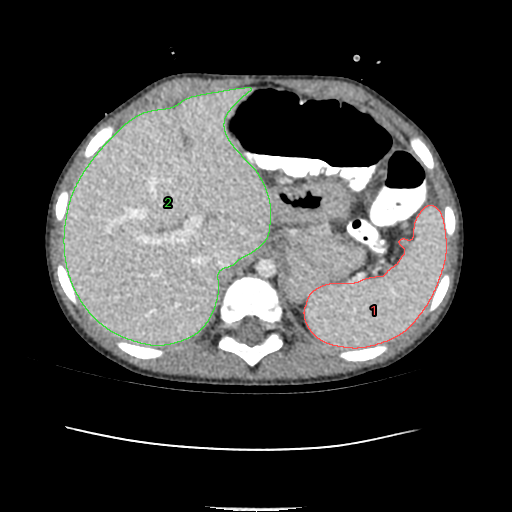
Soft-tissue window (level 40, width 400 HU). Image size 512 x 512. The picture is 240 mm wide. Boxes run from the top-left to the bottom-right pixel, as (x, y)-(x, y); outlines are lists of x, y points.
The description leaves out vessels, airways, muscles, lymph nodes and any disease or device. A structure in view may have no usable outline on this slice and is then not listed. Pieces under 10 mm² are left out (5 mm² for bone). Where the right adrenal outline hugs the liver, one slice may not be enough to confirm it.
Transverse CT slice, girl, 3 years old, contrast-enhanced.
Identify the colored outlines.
1: spleen
2: liver
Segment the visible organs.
| Structure | Location |
|---|---|
| Liver | outline (244, 87) (251, 90) (230, 109) (223, 125) (230, 142) (256, 170) (265, 186) (270, 203) (267, 238) (254, 251) (219, 271) (214, 309) (205, 325) (194, 335) (170, 344) (150, 345) (110, 331) (82, 304) (66, 268) (64, 225) (76, 183) (102, 146) (135, 116) (172, 107) (191, 96) |
| Large bowel | outline (258, 87) (278, 87) (303, 97) (336, 97) (350, 102) (376, 117) (392, 133) (396, 143) (421, 162) (427, 174) (425, 200) (408, 219) (379, 229) (380, 236) (388, 242) (385, 253) (375, 255) (366, 245) (352, 238) (345, 228) (352, 218) (368, 215) (380, 186) (376, 175) (371, 177) (363, 191) (354, 192) (337, 177) (295, 178) (280, 170) (262, 169) (235, 145) (226, 131) (226, 118) |
| Vertebral canal | (236, 316)-(264, 343) |
| Stomach | outline (312, 179) (335, 180) (348, 189) (353, 198) (353, 205) (348, 216) (340, 220) (284, 222) (278, 219) (273, 212) (269, 194) (270, 188) (296, 187); outline (290, 247) (297, 250) (315, 265) (337, 276) (335, 279) (322, 283) (311, 289) (299, 303) (295, 303) (293, 301) (286, 286) (289, 267) (285, 257) (285, 251) |
| Pancreas | outline (304, 225) (324, 228) (338, 242) (363, 248) (366, 252) (363, 262) (346, 275) (339, 275) (318, 265) (290, 241) (298, 232) (298, 227) |
| Spleen | outline (427, 205) (435, 206) (443, 218) (446, 253) (435, 290) (415, 321) (399, 335) (366, 347) (337, 346) (317, 338) (304, 319) (309, 294) (329, 283) (353, 283) (382, 276) (404, 253) (398, 241) (412, 238) (416, 217) |
| Bone | (55, 192)-(68, 219); (57, 266)-(75, 302); (85, 127)-(112, 156); (118, 342)-(161, 359); outline (274, 334) (282, 342) (281, 346) (275, 351) (263, 356) (253, 365) (250, 365) (237, 354) (222, 349) (219, 346) (220, 341) (228, 337) (238, 343) (242, 343) (249, 347) (253, 347) (256, 345) (263, 344) (270, 336); (221, 277)-(281, 323); (341, 346)-(385, 361); (412, 139)-(433, 168); (430, 276)-(449, 309); (444, 207)-(455, 234) |
| Body surface (skin) | outline (181, 73) (346, 78) (382, 96) (423, 132) (455, 190) (461, 211) (463, 249) (459, 278) (449, 307) (421, 343) (390, 365) (341, 381) (279, 387) (220, 386) (171, 382) (134, 373) (104, 356) (75, 330) (58, 303) (46, 260) (46, 220) (58, 178) (76, 148) (104, 116) (148, 85) |